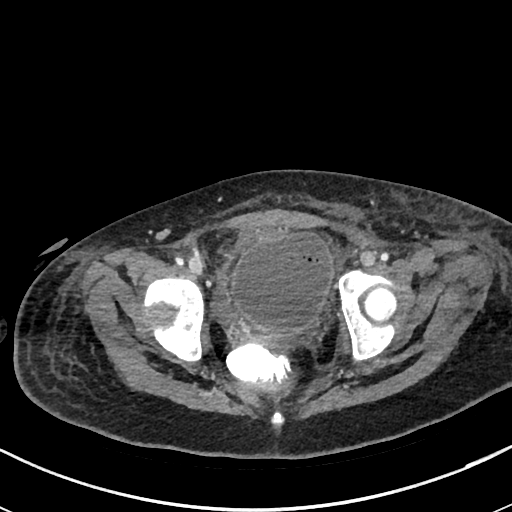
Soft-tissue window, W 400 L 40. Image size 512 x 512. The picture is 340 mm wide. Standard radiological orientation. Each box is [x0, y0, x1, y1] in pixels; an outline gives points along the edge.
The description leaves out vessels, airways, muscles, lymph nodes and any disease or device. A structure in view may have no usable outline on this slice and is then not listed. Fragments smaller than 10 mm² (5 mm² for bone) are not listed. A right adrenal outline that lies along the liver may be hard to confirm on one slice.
CT, axial slice, 13 y, male, with contrast.
Outlined structures:
Rectum: outline 251,341 258,342 286,355 297,365 299,377 295,386 287,395 270,397 242,383 231,374 225,361 227,353 233,348. The left femoral head is at outline 380,288 388,290 393,295 396,304 393,314 386,319 375,319 370,316 366,310 366,299 369,293 373,290. Other bones at outline 165,278 187,279 198,288 201,294 203,304 199,332 201,355 196,360 182,359 167,350 154,334 158,328 165,330 172,326 180,311 179,306 163,300 147,306 144,304 150,284; [273, 413, 281, 422]; outline 353,271 359,271 371,276 377,275 390,282 390,284 379,282 371,285 357,298 360,314 373,327 382,328 390,325 394,332 389,343 381,351 363,359 354,357 351,336 342,309 339,288 340,278. The outer skin contour is at outline 267,170 322,170 387,180 438,192 510,220 511,388 449,419 399,439 300,461 246,461 136,447 66,423 40,408 25,394 14,370 10,328 34,274 52,252 149,206 221,180.